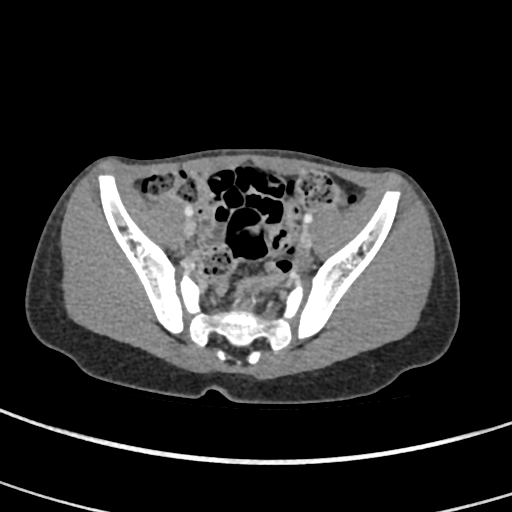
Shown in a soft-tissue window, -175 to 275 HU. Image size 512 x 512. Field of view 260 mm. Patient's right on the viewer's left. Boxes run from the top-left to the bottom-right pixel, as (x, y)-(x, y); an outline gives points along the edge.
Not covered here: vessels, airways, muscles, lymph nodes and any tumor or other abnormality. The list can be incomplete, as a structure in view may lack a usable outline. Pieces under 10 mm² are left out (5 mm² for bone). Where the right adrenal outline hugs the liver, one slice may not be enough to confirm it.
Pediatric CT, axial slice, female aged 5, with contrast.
Structures:
| Structure | Location |
|---|---|
| Small intestine | outline (242, 163) (255, 164) (279, 176) (296, 174) (293, 195) (284, 202) (283, 214) (278, 223) (245, 227) (221, 243) (204, 246) (196, 218) (196, 208) (207, 192) (202, 177); (214, 278)-(229, 295) |
| Large intestine | (137, 170)-(205, 205); outline (307, 170) (327, 173) (337, 186) (338, 200) (332, 208) (303, 214) (296, 252) (267, 255) (255, 262) (240, 261) (230, 274) (213, 283) (203, 280) (199, 272) (199, 261) (204, 250) (223, 244) (245, 229) (280, 223) (284, 217) (286, 202) (295, 195) (299, 175); (258, 258)-(294, 293) |
| Rectum | (236, 278)-(257, 298) |
| Skeleton | outline (101, 175) (110, 175) (114, 178) (120, 200) (128, 215) (165, 254) (174, 268) (175, 292) (182, 312) (181, 331) (170, 331) (159, 321) (143, 284) (117, 242) (101, 202); (180, 273)-(199, 313); (190, 312)-(291, 350); (249, 352)-(259, 363); (284, 283)-(302, 317); outline (387, 191) (397, 191) (399, 197) (390, 228) (379, 249) (344, 292) (322, 327) (315, 333) (300, 338) (300, 317) (318, 270) (366, 226) |
| Outer skin contour | outline (217, 149) (291, 150) (359, 166) (392, 168) (411, 177) (435, 208) (456, 265) (459, 318) (447, 349) (432, 362) (404, 373) (369, 395) (322, 403) (261, 405) (239, 403) (213, 394) (174, 397) (102, 381) (41, 342) (26, 316) (28, 275) (46, 221) (75, 177) (95, 161) (111, 156) (156, 159) |